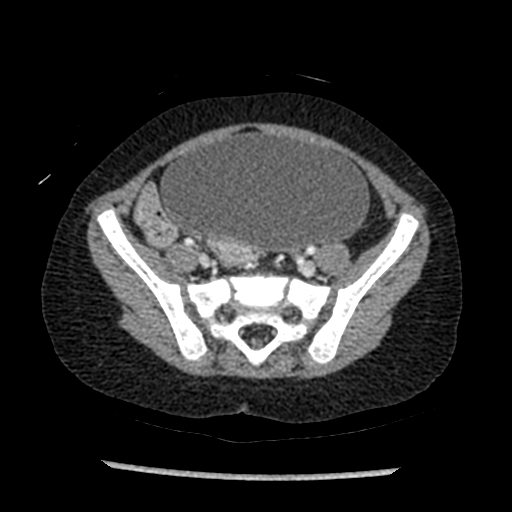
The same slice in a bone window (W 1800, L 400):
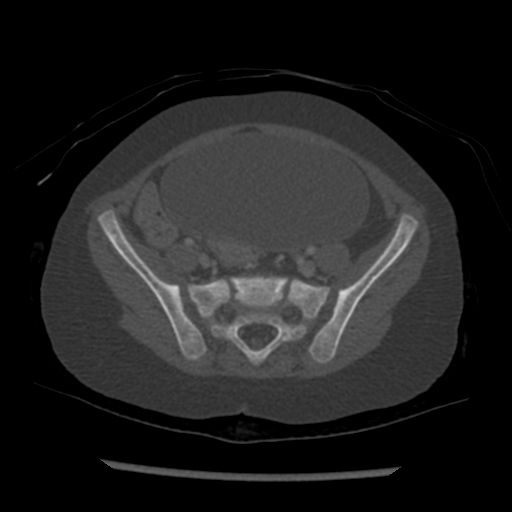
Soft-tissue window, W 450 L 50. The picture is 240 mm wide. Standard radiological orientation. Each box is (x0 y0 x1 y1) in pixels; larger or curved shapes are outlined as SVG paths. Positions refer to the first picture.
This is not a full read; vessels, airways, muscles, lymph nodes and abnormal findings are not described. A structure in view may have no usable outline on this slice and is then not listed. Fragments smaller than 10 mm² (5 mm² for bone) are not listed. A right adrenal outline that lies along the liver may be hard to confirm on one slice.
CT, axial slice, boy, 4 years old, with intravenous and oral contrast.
Anatomy:
- Large intestine: outline M149 182L155 183L159 206L164 216L177 231L172 243L164 249L156 247L149 242L132 215L134 205L140 192Z; (206 240 259 268)
- Urinary bladder: outline M246 134L279 136L316 144L352 161L367 189V206L356 229L342 239L268 249L232 237L199 236L178 227L162 203L161 181L167 167L196 149L227 137Z
- Bones: outline M107 210L113 211L126 239L146 265L161 280L179 286L183 311L200 332L206 348L205 352L197 359H188L182 353L170 321L154 293L117 252L104 233L98 216Z; (188 279 230 318); outline M250 313L276 315L285 324L292 326L303 324L306 327V330L301 337L281 342L262 361L255 364L251 362L231 340L221 335L215 336L210 328L212 323L211 320L215 324L224 326L231 324L239 316H245Z with a hole M254 322L267 323L277 330L275 337L268 344L258 350L251 349L237 334V330L242 325Z; (230 276 288 307); (287 279 329 319); outline M402 214L412 216L418 223L408 244L360 298L345 326L333 357L323 363L316 361L308 349L316 334L331 317L338 290L359 279L377 259L391 240Z
- Skin surface: outline M277 91L320 96L361 115L397 143L446 198L455 220L462 272V306L455 346L447 365L427 388L403 402L308 424L284 423L247 415L183 418L133 405L90 388L70 372L54 350L41 301L42 280L54 234L74 192L90 171L128 135L173 106L202 98Z